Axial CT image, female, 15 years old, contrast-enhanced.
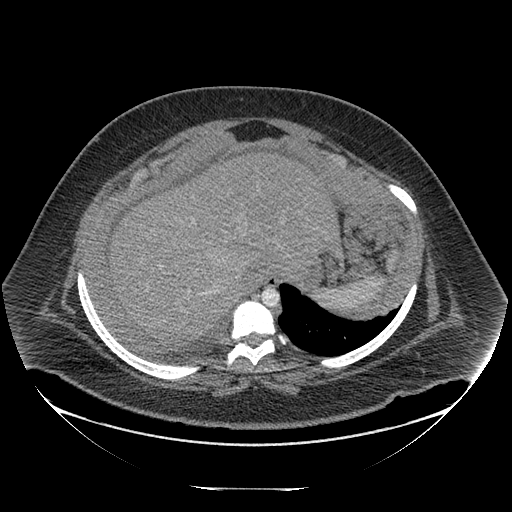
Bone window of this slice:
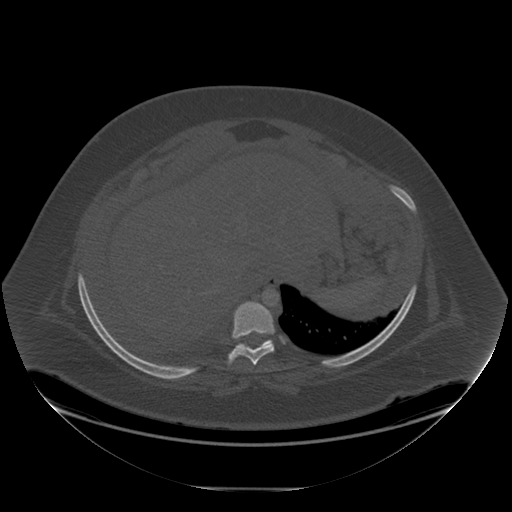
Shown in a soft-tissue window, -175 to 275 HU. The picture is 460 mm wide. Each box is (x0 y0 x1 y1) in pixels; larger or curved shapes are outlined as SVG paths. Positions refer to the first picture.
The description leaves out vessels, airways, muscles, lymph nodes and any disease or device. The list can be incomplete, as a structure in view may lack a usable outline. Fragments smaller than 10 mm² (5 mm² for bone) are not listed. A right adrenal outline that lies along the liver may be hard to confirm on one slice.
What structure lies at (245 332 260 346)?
Vertebral canal.
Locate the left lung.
Outline M283 284L295 288L301 296H305L337 318L351 322H371L390 314L392 317L371 339L349 351L336 355L308 351L293 343L279 324V317L283 312L281 299Z.
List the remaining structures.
Liver: outline M254 152H269L289 158L322 181L334 207L343 262L341 264L329 253L321 254L317 280L310 292L279 275L266 276L259 286L245 294L191 343L175 351L145 331L120 301L109 269L111 236L133 206L221 162Z
Spleen: (312 274 386 309); (386 250 400 272)
Bone: outline M79 274H81L84 279L88 295L98 318L110 335L127 351L143 360L157 365L192 367L196 368V370L180 378L167 379L140 370L115 353L97 333L84 310L78 288Z; outline M269 339L272 341L274 345V350L263 355L255 365L249 358L244 355L237 356L231 363L228 362V354L239 343H242L254 349L264 341Z; (232 301 274 338); (280 336 284 343); outline M413 285H415L416 290L414 298L407 313L400 324L383 343L367 355L343 366L333 367L322 363L323 360L343 356L374 339L394 319Z; outline M391 185L396 186L406 192L414 203L416 208L415 211L411 210L391 191Z
Body surface (skin): outline M205 86H273L334 96L381 118L419 152L449 194L506 295L504 317L492 355L471 384L447 383L417 395L401 397L371 413L334 423L296 429L242 431L192 427L138 415L96 399L24 363L9 323L2 282L56 185L93 136L123 112L164 94Z